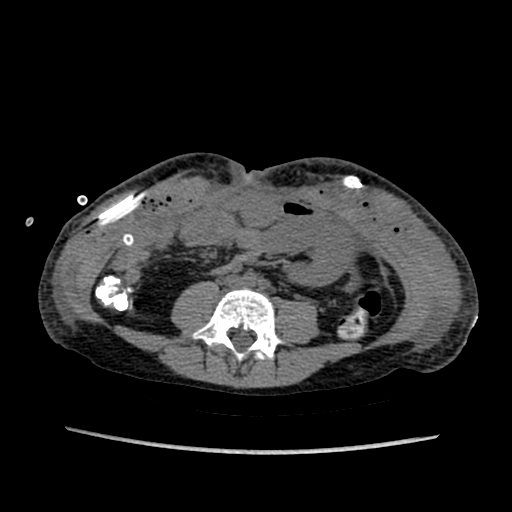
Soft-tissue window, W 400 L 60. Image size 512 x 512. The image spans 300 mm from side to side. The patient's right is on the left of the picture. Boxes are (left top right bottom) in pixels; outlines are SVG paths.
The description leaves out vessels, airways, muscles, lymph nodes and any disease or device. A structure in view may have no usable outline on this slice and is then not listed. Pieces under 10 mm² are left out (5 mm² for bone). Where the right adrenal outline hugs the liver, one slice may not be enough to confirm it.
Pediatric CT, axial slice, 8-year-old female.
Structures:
| Label | Position |
|---|---|
| Large intestine | (94 274 136 314); (337 287 384 339); about 10.1 cm² on this slice |
| Small intestine | outline M240 191L285 194L325 210L354 228L365 240V246L355 258L361 281L359 289L345 292L347 273L335 282L319 287L293 285L286 281L284 269L276 264L249 265L241 271L208 274L207 270L225 266L230 261L239 250L233 244L191 246L174 239L169 247L156 249L145 259L136 282L110 267L116 250L133 243L139 226Z; about 49.1 cm² on this slice |
| Skeleton | outline M245 289L262 295L271 305L274 333L279 340L271 357L262 352L263 358H260L257 355L261 351L259 349L249 348L257 339L256 332L249 326L245 329L231 326L226 330L225 333L233 349L223 343L212 342L208 344L202 337L194 336L210 321L218 304L226 294Z |
| Outer skin contour | outline M190 152L218 154L254 169L314 156L339 158L364 166L407 192L455 239L471 268L479 308L463 348L444 367L427 373L403 369L338 389L290 395H237L115 373L59 345L42 322L38 287L46 259L64 225L113 186L167 158Z |